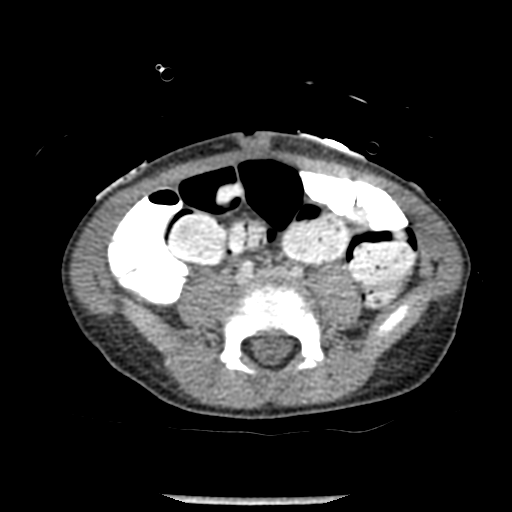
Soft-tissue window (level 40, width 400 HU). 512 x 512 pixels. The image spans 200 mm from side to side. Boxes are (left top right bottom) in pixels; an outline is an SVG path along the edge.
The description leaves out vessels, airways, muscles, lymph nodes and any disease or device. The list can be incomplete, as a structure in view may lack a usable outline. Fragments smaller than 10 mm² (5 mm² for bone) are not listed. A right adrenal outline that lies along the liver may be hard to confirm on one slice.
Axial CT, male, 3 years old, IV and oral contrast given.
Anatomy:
Small intestine at outline M305 168L366 182L380 188L396 202L408 223L401 227L372 229L348 221L306 193L300 173Z. Large intestine at outline M260 156L278 158L295 166L299 169L305 194L354 226L389 230L410 225L414 229L417 260L409 282L394 302L386 307L370 308L363 302L343 261L306 264L275 246L234 255L211 266L182 260L189 269L188 276L177 301L168 307L150 305L116 283L106 262L107 245L119 220L144 194L160 186L175 188L174 183L183 176Z. The bones are at outline M268 286L275 290L292 289L301 298L304 304L302 308L315 320L319 331V348L323 357L314 366L299 368L298 366L306 359L302 355L300 340L284 329L274 326L258 329L240 342L239 360L252 372L230 369L222 361L220 356L226 343L225 328L230 318L240 313L239 309L246 297L255 290Z; (380 305 407 331). The skin surface is at outline M258 131L304 133L342 144L417 185L454 226L468 256L467 287L449 348L435 371L419 386L383 401L313 415L260 421L209 417L170 405L122 374L97 351L76 324L63 291L62 262L74 230L98 195L130 170L168 152L225 134Z.